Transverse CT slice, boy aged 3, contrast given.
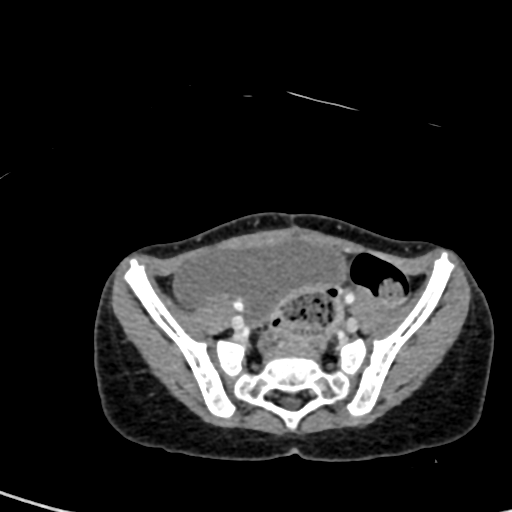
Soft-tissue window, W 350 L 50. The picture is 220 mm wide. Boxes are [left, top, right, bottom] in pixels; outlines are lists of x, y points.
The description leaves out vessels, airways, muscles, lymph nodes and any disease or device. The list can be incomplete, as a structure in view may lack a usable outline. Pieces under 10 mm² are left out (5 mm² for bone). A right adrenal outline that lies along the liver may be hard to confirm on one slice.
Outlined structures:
| Organ or tissue | Where |
|---|---|
| Bladder | outline 296,238 334,249 345,266 343,281 335,286 305,284 294,288 280,299 265,320 254,326 245,323 243,304 237,297 218,297 195,307 186,307 174,295 172,286 176,271 197,254 223,248 265,246 |
| Rectum | [258, 331, 281, 350] |
| Large bowel | outline 303,286 335,288 339,293 343,321 323,344 291,341 270,327 270,318 279,303 288,294; outline 360,251 376,254 402,268 410,281 410,295 404,304 395,309 386,309 362,288 355,286 350,281 348,265 352,257 |
| Bone | outline 133,259 143,266 154,293 182,330 194,341 206,345 207,356 217,372 225,395 234,407 228,417 216,415 209,409 184,354 151,316 126,280 125,275 131,267 130,261; [217, 341, 243, 375]; outline 285,358 311,360 321,372 327,375 342,373 348,381 346,394 337,401 323,403 308,411 294,427 290,427 274,411 249,403 236,395 235,385 243,375 250,378 258,376 270,362 with a hole 274,387 288,390 310,387 319,396 299,411 292,412 262,399 262,395; [341, 339, 365, 373]; outline 443,253 447,255 447,259 453,267 436,304 397,351 370,410 360,415 352,414 347,407 360,387 365,369 370,365 374,341 383,340 391,335 413,310 428,285 435,261 |
| Body surface (skin) | outline 264,212 328,216 387,237 433,243 447,248 463,261 485,297 494,332 485,402 477,422 465,435 438,447 371,461 330,463 276,459 249,462 203,459 147,447 127,439 110,424 97,391 93,334 98,303 113,270 124,258 141,248 182,239 242,216 |